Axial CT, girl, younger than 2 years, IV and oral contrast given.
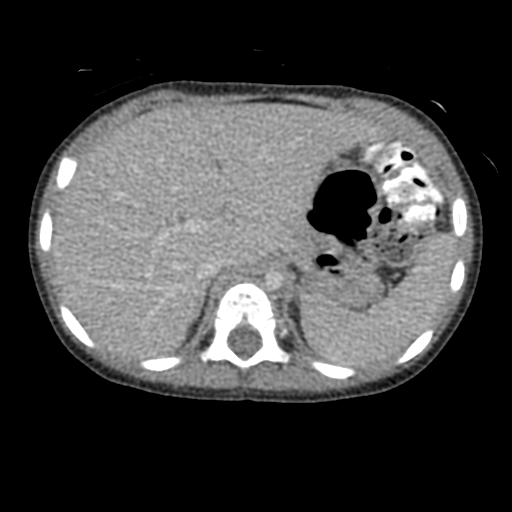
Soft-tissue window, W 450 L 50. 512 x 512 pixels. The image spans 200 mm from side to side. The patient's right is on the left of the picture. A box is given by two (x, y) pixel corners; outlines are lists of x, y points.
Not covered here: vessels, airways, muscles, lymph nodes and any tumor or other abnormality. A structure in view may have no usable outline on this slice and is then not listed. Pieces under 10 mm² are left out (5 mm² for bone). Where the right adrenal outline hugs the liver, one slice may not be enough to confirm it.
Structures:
Liver: outline (244, 103) (326, 110) (368, 122) (387, 133) (350, 145) (316, 173) (287, 238) (276, 249) (252, 259) (206, 261) (197, 267) (197, 276) (201, 280) (197, 301) (185, 336) (175, 350) (152, 357) (133, 357) (110, 350) (91, 335) (70, 310) (54, 274) (56, 224) (78, 167) (98, 143) (150, 112) (165, 108); area 73.4 cm². The right adrenal is at (194, 288)-(204, 320). The vertebral canal is at (228, 326)-(259, 356). Spleen: outline (441, 233) (449, 234) (455, 242) (449, 278) (431, 317) (409, 341) (381, 359) (362, 364) (332, 362) (312, 350) (304, 335) (300, 315) (300, 301) (305, 292) (317, 292) (352, 313) (363, 313) (381, 302) (401, 282) (425, 243); area 14.4 cm². Stomach: outline (345, 166) (366, 169) (379, 187) (369, 240) (382, 291) (361, 307) (346, 305) (321, 292) (307, 279) (300, 265) (302, 254) (316, 243) (303, 221) (310, 194) (324, 174); area 13.5 cm². Large bowel: outline (379, 140) (396, 140) (409, 147) (443, 200) (441, 213) (431, 234) (411, 261) (400, 267) (384, 262) (372, 242) (384, 198) (381, 181) (373, 168) (362, 161) (361, 151) (368, 143); area 10.0 cm². Bone at (40, 213)-(52, 250); (57, 158)-(76, 188); outline (62, 306) (69, 310) (83, 328) (92, 342) (92, 346) (89, 346) (81, 341) (66, 325) (62, 317); (142, 357)-(179, 370); outline (243, 283) (251, 283) (259, 288) (269, 301) (275, 321) (273, 335) (277, 346) (287, 356) (286, 361) (266, 359) (242, 367) (228, 359) (208, 358) (204, 360) (202, 358) (215, 337) (215, 320) (222, 298) (230, 288) with a hole (244, 313) (248, 317) (248, 322) (260, 332) (263, 343) (262, 347) (245, 361) (236, 356) (226, 343) (229, 331) (241, 320); (313, 362)-(353, 378); (398, 330)-(431, 362); (450, 261)-(464, 291); (452, 198)-(466, 235). The body surface (skin) is at outline (177, 79) (334, 84) (382, 92) (415, 105) (440, 127) (463, 162) (475, 189) (482, 221) (482, 252) (469, 305) (449, 340) (426, 367) (391, 389) (348, 399) (310, 403) (201, 400) (151, 393) (115, 383) (89, 369) (65, 347) (43, 308) (29, 260) (29, 217) (40, 174) (59, 143) (96, 108) (142, 86).